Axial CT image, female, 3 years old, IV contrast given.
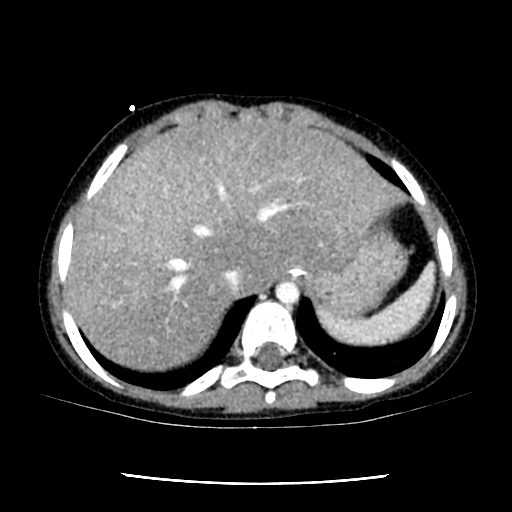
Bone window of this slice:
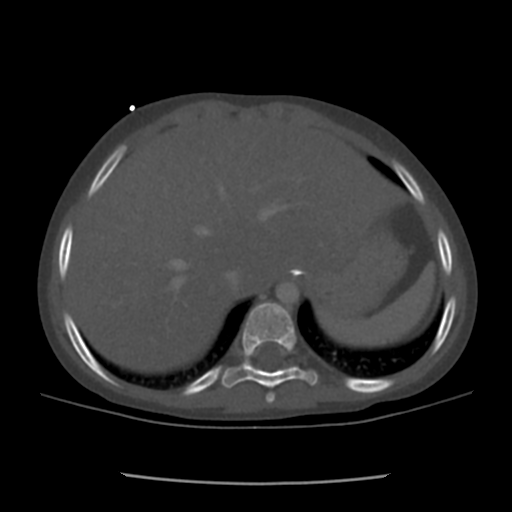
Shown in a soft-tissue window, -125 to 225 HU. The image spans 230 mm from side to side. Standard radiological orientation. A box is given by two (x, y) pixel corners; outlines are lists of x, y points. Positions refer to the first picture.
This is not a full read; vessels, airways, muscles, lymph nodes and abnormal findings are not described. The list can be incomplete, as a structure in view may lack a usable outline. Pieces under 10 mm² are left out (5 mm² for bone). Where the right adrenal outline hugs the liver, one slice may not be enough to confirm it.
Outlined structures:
- Liver: outline (240, 118) (278, 120) (335, 136) (346, 142) (384, 180) (409, 197) (375, 219) (349, 260) (339, 268) (320, 270) (291, 266) (268, 288) (254, 294) (245, 293) (240, 268) (224, 269) (221, 276) (231, 299) (202, 354) (188, 363) (165, 370) (140, 371) (124, 367) (93, 345) (74, 319) (64, 297) (80, 218) (108, 178) (152, 140) (183, 127)
- Right lung: (106, 364)-(132, 379); outline (242, 302) (248, 302) (248, 307) (239, 324) (235, 336) (225, 352) (216, 361) (209, 364) (205, 358) (213, 347) (224, 327) (226, 318) (231, 310)
- Spinal canal: (257, 345)-(280, 370)
- Stomach: outline (384, 216) (391, 219) (398, 238) (407, 250) (408, 268) (401, 281) (375, 309) (358, 317) (333, 313) (290, 277) (288, 270) (292, 267) (322, 272) (344, 267) (368, 229)
- Left lung: outline (306, 301) (308, 302) (309, 307) (311, 309) (313, 321) (323, 338) (324, 344) (321, 343) (319, 346) (331, 346) (331, 350) (327, 352) (328, 356) (321, 355) (315, 351) (300, 332) (300, 328) (298, 326) (298, 311); outline (433, 322) (436, 323) (435, 333) (427, 348) (412, 363) (392, 373) (371, 375) (369, 371) (364, 371) (368, 368) (364, 363) (359, 363) (352, 368) (348, 365) (345, 359) (340, 357) (339, 351) (344, 349) (349, 352) (374, 352) (404, 346) (419, 338); (378, 166)-(396, 180)
- Spleen: outline (430, 260) (434, 261) (436, 270) (431, 299) (419, 323) (404, 336) (380, 345) (353, 345) (335, 339) (320, 323) (316, 313) (318, 304) (331, 314) (345, 318) (360, 319) (379, 311) (407, 289)
- Bones: (57, 225)-(72, 280); outline (65, 312) (71, 316) (83, 342) (93, 358) (105, 374) (117, 385) (110, 383) (99, 376) (80, 357) (66, 331) (63, 317); outline (122, 145) (124, 145) (126, 149) (113, 171) (98, 190) (89, 198) (88, 191) (96, 174) (105, 161) (118, 147); (183, 366)-(221, 395); outline (264, 302) (279, 304) (287, 310) (293, 325) (295, 342) (288, 351) (277, 342) (265, 341) (258, 345) (248, 357) (250, 364) (267, 372) (290, 366) (297, 366) (304, 371) (311, 370) (317, 375) (317, 381) (313, 385) (304, 379) (297, 378) (288, 379) (273, 387) (253, 380) (240, 381) (228, 388) (222, 384) (224, 371) (227, 368) (238, 367) (245, 360) (242, 334) (250, 312); (345, 378)-(393, 393); outline (393, 161) (401, 165) (415, 180) (423, 194) (423, 204) (415, 199) (411, 194) (396, 172) (393, 166); outline (452, 296) (455, 298) (455, 312) (450, 328) (442, 344) (434, 353) (432, 353) (436, 335) (442, 320) (446, 304); (437, 229)-(452, 275)
- Skin surface: outline (198, 93) (294, 96) (338, 106) (386, 130) (423, 166) (445, 195) (461, 225) (473, 260) (476, 281) (475, 312) (469, 335) (461, 352) (442, 376) (414, 394) (351, 412) (267, 421) (206, 421) (114, 403) (87, 388) (68, 371) (47, 337) (38, 296) (42, 249) (56, 206) (88, 153) (123, 117) (153, 102)